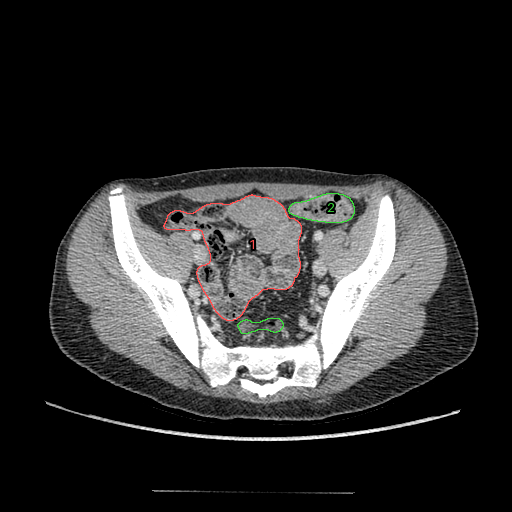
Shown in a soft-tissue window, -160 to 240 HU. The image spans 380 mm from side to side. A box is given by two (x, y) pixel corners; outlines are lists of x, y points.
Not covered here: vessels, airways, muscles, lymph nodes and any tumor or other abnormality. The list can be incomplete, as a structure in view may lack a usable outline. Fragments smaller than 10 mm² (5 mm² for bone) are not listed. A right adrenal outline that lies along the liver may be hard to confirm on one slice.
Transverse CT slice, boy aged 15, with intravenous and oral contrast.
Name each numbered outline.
1: small bowel
2: large bowel
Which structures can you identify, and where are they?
- Small bowel: outline (251, 194) (274, 199) (290, 218) (300, 223) (300, 268) (291, 286) (263, 289) (248, 302) (239, 317) (226, 320) (215, 311) (197, 278) (197, 268) (210, 260) (202, 232) (198, 229) (166, 229) (163, 225) (167, 215) (174, 210) (192, 213) (206, 204) (229, 204)
- Large bowel: outline (267, 318) (279, 318) (283, 323) (282, 328) (276, 332) (267, 329) (258, 329) (248, 333) (241, 333) (237, 326) (237, 324) (240, 321) (245, 319) (250, 320) (252, 322) (259, 322); outline (326, 193) (338, 193) (349, 197) (354, 206) (354, 213) (352, 217) (342, 222) (325, 222) (306, 219) (289, 213) (288, 208) (292, 203) (305, 201)
- Bone: outline (117, 188) (125, 202) (135, 243) (146, 263) (159, 275) (179, 283) (194, 323) (196, 325) (200, 318) (211, 334) (227, 348) (296, 347) (315, 336) (313, 343) (321, 363) (324, 353) (320, 340) (322, 318) (328, 300) (337, 283) (356, 270) (366, 258) (376, 232) (380, 201) (385, 196) (393, 207) (393, 258) (370, 292) (337, 355) (329, 365) (319, 368) (313, 386) (284, 387) (264, 397) (242, 386) (242, 380) (264, 385) (284, 376) (290, 377) (294, 367) (287, 361) (279, 363) (275, 376) (269, 379) (255, 377) (245, 365) (239, 365) (229, 381) (212, 385) (203, 367) (194, 365) (178, 347) (155, 312) (149, 296) (125, 272) (118, 259) (109, 201) (112, 191)
- Body surface (skin): outline (260, 166) (307, 168) (340, 174) (381, 174) (399, 180) (423, 197) (447, 225) (465, 267) (477, 316) (477, 336) (467, 358) (423, 385) (375, 407) (318, 421) (283, 422) (212, 419) (172, 409) (97, 377) (60, 349) (52, 335) (49, 319) (56, 255) (70, 224) (99, 188) (123, 178) (159, 178) (199, 170)